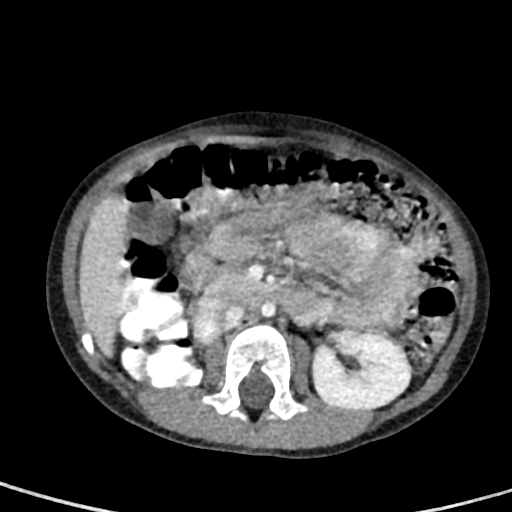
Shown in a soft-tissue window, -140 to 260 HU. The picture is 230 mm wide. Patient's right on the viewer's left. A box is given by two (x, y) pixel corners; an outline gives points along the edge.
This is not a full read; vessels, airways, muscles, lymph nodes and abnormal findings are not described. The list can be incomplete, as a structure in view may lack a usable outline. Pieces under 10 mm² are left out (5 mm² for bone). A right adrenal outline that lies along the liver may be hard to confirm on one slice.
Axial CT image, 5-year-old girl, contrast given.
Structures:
Liver: outline (108, 195) (129, 204) (121, 218) (125, 236) (115, 285) (114, 346) (110, 358) (96, 343) (80, 299) (80, 260) (84, 237) (96, 205)
Gallbladder: (123, 204)-(174, 242)
Duodenum: (186, 294)-(229, 346)
Small intestine: outline (279, 205) (313, 208) (379, 228) (411, 251) (419, 282) (403, 301) (404, 320) (394, 339) (368, 329) (331, 324) (320, 331) (304, 327) (293, 322) (275, 301) (267, 297) (256, 307) (246, 310) (223, 296) (184, 288) (170, 247) (180, 228) (203, 235) (234, 214)
Large intestine: outline (130, 236) (165, 249) (170, 268) (181, 280) (178, 293) (184, 299) (195, 355) (203, 366) (198, 386) (151, 387) (133, 379) (120, 364) (120, 350) (128, 340) (116, 331) (116, 294) (122, 250); outline (202, 142) (249, 146) (272, 154) (312, 151) (325, 160) (333, 157) (363, 158) (379, 165) (436, 206) (447, 226) (458, 267) (460, 291) (447, 339) (422, 374) (414, 373) (406, 349) (397, 341) (406, 322) (406, 299) (420, 284) (417, 258) (411, 248) (389, 230) (317, 207) (277, 203) (236, 211) (208, 231) (196, 232) (175, 222) (169, 209) (161, 203) (130, 202) (121, 196) (131, 176) (179, 146)
Left kidney: outline (333, 330) (372, 332) (399, 345) (410, 369) (406, 388) (390, 402) (374, 409) (349, 408) (323, 401) (313, 382) (313, 356) (316, 348)
Bones: (82, 334)-(93, 353); outline (260, 325) (273, 328) (284, 339) (290, 362) (289, 393) (294, 402) (306, 408) (305, 411) (298, 411) (287, 419) (281, 418) (270, 409) (275, 388) (261, 368) (268, 361) (265, 356) (253, 360) (249, 371) (238, 384) (239, 405) (236, 409) (245, 419) (230, 415) (230, 411) (221, 414) (213, 405) (202, 400) (205, 396) (213, 396) (222, 390) (225, 383) (227, 355) (235, 337) (244, 330)
Skin surface: outline (244, 110) (314, 116) (347, 126) (389, 146) (446, 190) (465, 212) (479, 236) (489, 269) (489, 309) (477, 353) (455, 389) (431, 412) (397, 433) (342, 453) (303, 459) (258, 457) (182, 445) (126, 421) (103, 405) (76, 376) (57, 344) (46, 302) (48, 251) (59, 214) (79, 182) (104, 159) (131, 144) (196, 120)